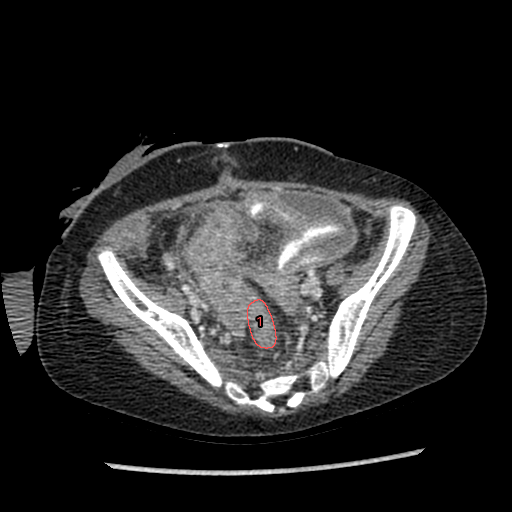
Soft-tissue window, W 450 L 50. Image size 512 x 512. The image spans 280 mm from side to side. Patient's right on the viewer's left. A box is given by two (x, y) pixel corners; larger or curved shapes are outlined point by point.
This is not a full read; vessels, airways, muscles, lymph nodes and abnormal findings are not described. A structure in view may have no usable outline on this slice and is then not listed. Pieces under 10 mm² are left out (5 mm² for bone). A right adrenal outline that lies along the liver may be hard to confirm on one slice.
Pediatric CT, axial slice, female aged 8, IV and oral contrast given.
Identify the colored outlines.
1: rectum
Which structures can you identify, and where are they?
[{"structure": "rectum", "location": ["(247, 299)-(276, 348)"]},
{"structure": "skeleton", "location": ["outline (107, 250) (113, 254) (129, 279) (149, 300) (178, 315) (188, 323) (220, 375) (220, 385) (209, 382) (176, 353) (154, 329) (125, 305) (110, 283) (99, 259) (99, 255)", "outline (287, 376) (296, 377) (284, 392) (268, 394) (265, 397) (265, 400) (274, 407) (271, 411) (264, 410) (255, 404) (239, 403) (228, 394) (226, 388) (227, 383) (231, 382) (235, 384) (252, 401) (259, 399) (265, 394) (265, 391) (261, 385) (263, 383) (279, 377)", "(288, 392)-(303, 406)", "outline (394, 206) (406, 208) (414, 216) (408, 244) (397, 265) (373, 297) (348, 362) (336, 376) (329, 374) (326, 379) (323, 375) (320, 378) (323, 385) (315, 391) (309, 371) (319, 362) (323, 362) (326, 367) (329, 365) (328, 339) (332, 320) (340, 304) (363, 287) (379, 265) (389, 238) (390, 210)"]},
{"structure": "outer skin contour", "location": ["outline (258, 137) (285, 137) (314, 144) (344, 158) (400, 176) (437, 202) (473, 250) (485, 283) (483, 329) (467, 358) (442, 379) (384, 405) (304, 431) (265, 437) (213, 437) (178, 431) (93, 405) (60, 388) (36, 354) (20, 345) (14, 337) (1, 300) (1, 279) (15, 272) (39, 273) (60, 237) (66, 209) (93, 188) (131, 150) (182, 142) (225, 142)"]}]